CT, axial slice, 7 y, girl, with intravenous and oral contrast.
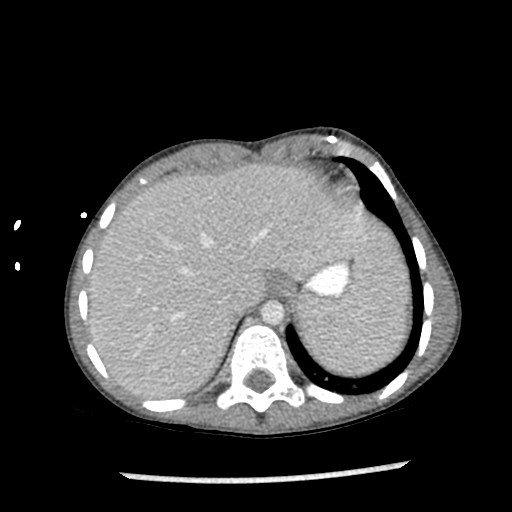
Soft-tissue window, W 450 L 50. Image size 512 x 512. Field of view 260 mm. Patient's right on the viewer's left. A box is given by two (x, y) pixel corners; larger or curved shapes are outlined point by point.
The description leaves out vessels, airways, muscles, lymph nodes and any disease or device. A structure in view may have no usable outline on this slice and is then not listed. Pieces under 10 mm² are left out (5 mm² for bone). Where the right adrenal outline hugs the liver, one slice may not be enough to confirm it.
Outlined structures:
- Spinal canal: (248, 371)-(270, 390)
- Left lung: outline (289, 329) (293, 331) (301, 347) (316, 366) (315, 370) (313, 370) (309, 374) (303, 369) (290, 348) (287, 336) (287, 332); outline (347, 158) (363, 165) (379, 181) (387, 193) (411, 243) (417, 264) (422, 300) (419, 336) (408, 361) (399, 372) (390, 378) (379, 374) (400, 358) (410, 342) (414, 329) (412, 270) (402, 243) (394, 229) (365, 203) (362, 196) (362, 187) (356, 174) (344, 162)
- Heart: (326, 174)-(356, 207)
- Esophagus: (266, 272)-(286, 293)
- Liver: outline (260, 162) (285, 164) (309, 172) (320, 192) (342, 210) (361, 205) (364, 225) (360, 252) (332, 257) (312, 269) (301, 281) (288, 273) (268, 270) (265, 273) (264, 298) (237, 321) (217, 369) (203, 386) (187, 395) (157, 400) (131, 393) (108, 370) (96, 346) (90, 322) (90, 281) (106, 233) (124, 207) (152, 186) (178, 178) (218, 176)
- Spleen: outline (367, 213) (391, 230) (403, 255) (411, 291) (411, 324) (403, 347) (388, 363) (362, 375) (337, 375) (323, 367) (302, 340) (297, 327) (297, 300) (304, 293) (337, 303) (348, 295) (356, 278) (356, 256) (363, 249)
- Stomach: (300, 257)-(354, 301)
- Bones: (78, 290)-(87, 319); (82, 249)-(93, 273); (87, 344)-(107, 377); (99, 203)-(115, 228); (143, 399)-(184, 412); outline (255, 325) (264, 326) (277, 336) (285, 356) (287, 374) (303, 393) (303, 402) (298, 406) (291, 405) (284, 399) (274, 400) (263, 411) (256, 410) (247, 402) (236, 402) (225, 409) (218, 405) (218, 398) (232, 385) (230, 365) (237, 339) (244, 330) with a hole (257, 366) (269, 370) (275, 378) (275, 383) (260, 394) (242, 383) (251, 369); outline (311, 385) (317, 386) (319, 388) (337, 394) (341, 396) (343, 399) (339, 403) (323, 402) (308, 393) (307, 389); outline (376, 162) (379, 164) (387, 176) (395, 193) (395, 198) (389, 193) (379, 177) (370, 169) (370, 167); (379, 372)-(407, 399); (413, 237)-(426, 269); (418, 320)-(431, 355); (424, 283)-(433, 315)
- Skin surface: outline (309, 127) (337, 128) (371, 147) (388, 166) (439, 244) (453, 273) (461, 306) (459, 333) (446, 361) (421, 386) (384, 411) (358, 423) (305, 435) (254, 438) (208, 433) (142, 419) (114, 405) (93, 386) (79, 367) (68, 342) (64, 321) (68, 273) (78, 244) (94, 214) (132, 169) (170, 146) (197, 139) (255, 140)